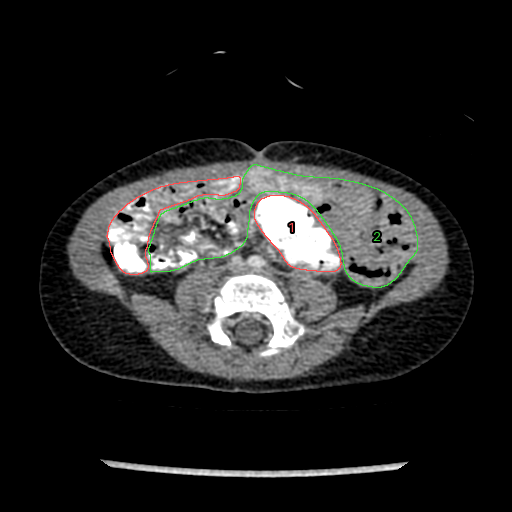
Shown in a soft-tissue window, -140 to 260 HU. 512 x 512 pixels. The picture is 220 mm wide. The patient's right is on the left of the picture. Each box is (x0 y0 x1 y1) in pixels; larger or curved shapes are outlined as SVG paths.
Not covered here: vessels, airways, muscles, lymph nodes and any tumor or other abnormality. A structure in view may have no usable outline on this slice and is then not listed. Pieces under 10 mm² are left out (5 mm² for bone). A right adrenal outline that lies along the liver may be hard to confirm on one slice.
CT, axial slice, 2 y, boy, with intravenous and oral contrast.
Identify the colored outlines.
1: large intestine
2: small intestine
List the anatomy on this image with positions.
- Small intestine: outline M253 164L297 175L354 181L385 192L411 216L417 235L416 252L387 285L372 287L357 283L346 273L340 246L317 211L297 195L265 191L251 205L247 237L237 249L221 257L198 259L178 269L151 272L148 247L160 214L199 198L234 196L242 187L244 174Z
- Large intestine: outline M233 176L240 177L239 188L236 191L225 195H198L159 211L145 250L148 263L146 271L129 274L118 267L110 252L106 235L111 220L127 203L160 186Z; outline M269 195L294 198L315 214L337 247L341 262L337 270H306L287 264L254 219L257 202Z
- Bones: outline M248 274L261 276L273 282L283 296L291 317L304 330L292 344L287 347H278L277 352L269 355H261V353L270 348L268 344L274 330L269 318L263 313L235 311L223 317L220 326L230 341L228 346L213 341L208 328L217 317L214 300L221 296L220 291L226 282L230 278Z
- Skin surface: outline M201 138H228L253 145L282 141L326 144L383 163L430 190L460 225L473 265L469 308L451 341L429 361L398 377L279 394L225 393L131 381L96 371L72 357L52 334L40 302V261L50 230L76 198L112 172L168 146Z